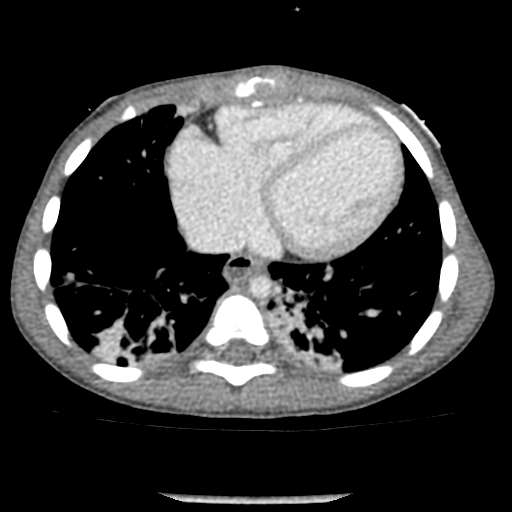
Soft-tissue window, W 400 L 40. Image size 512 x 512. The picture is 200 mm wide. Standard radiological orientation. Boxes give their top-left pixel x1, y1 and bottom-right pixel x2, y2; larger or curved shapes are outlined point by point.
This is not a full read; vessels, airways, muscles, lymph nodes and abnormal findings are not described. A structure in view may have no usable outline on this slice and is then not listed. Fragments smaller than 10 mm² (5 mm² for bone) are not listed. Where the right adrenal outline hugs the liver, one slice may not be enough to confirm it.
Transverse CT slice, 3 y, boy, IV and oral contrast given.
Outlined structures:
- Vertebral canal: x1=222 y1=339 x2=251 y2=366
- Right lung: outline [159, 106, 172, 106, 175, 109, 173, 117, 182, 120, 163, 150, 161, 161, 175, 229, 186, 252, 226, 256, 220, 270, 226, 287, 215, 298, 203, 327, 182, 348, 176, 339, 176, 321, 170, 316, 170, 311, 161, 306, 138, 338, 133, 338, 126, 327, 126, 307, 107, 326, 93, 332, 94, 343, 85, 348, 68, 326, 51, 279, 52, 240, 62, 196, 71, 176, 104, 136, 135, 118, 141, 124, 144, 117]; x1=155 y1=333 x2=167 y2=350; area 39.2 cm²
- Left lung: outline [405, 150, 423, 174, 437, 209, 441, 261, 437, 287, 425, 318, 410, 338, 388, 357, 363, 365, 359, 358, 348, 359, 328, 341, 326, 332, 332, 326, 322, 311, 311, 304, 317, 292, 334, 278, 337, 271, 335, 263, 366, 242, 400, 203, 406, 185] with a hole [376, 278, 374, 287, 364, 290, 359, 298, 355, 287] with a hole [371, 305, 387, 309, 374, 319, 360, 318, 355, 314, 361, 307]; area 20.7 cm²
- Heart: outline [272, 94, 308, 95, 341, 102, 380, 120, 394, 135, 401, 149, 403, 182, 395, 205, 358, 245, 326, 260, 290, 262, 245, 250, 219, 253, 192, 250, 178, 227, 168, 186, 167, 159, 172, 142, 188, 120, 205, 106]; area 50.1 cm²
- Esophagus: x1=223 y1=252 x2=261 y2=283; area 1.4 cm²
- Bone: x1=34 y1=250 x2=50 y2=289; x1=42 y1=197 x2=59 y2=231; x1=45 y1=304 x2=68 y2=343; x1=64 y1=139 x2=90 y2=174; x1=93 y1=364 x2=141 y2=382; x1=122 y1=107 x2=133 y2=120; outline [208, 360, 213, 360, 235, 367, 263, 363, 270, 365, 274, 370, 271, 373, 261, 373, 255, 375, 242, 384, 235, 385, 221, 375, 218, 375, 210, 371, 203, 371, 196, 367, 197, 363]; x1=206 y1=295 x2=268 y2=345; x1=236 y1=83 x2=249 y2=96; x1=341 y1=366 x2=391 y2=386; outline [376, 107, 389, 112, 397, 118, 414, 135, 426, 153, 430, 162, 432, 172, 432, 175, 430, 177, 392, 127, 375, 109]; x1=410 y1=311 x2=441 y2=353; x1=439 y1=201 x2=456 y2=246; x1=439 y1=255 x2=458 y2=300
- Body surface (skin): outline [257, 65, 292, 66, 352, 80, 401, 103, 425, 124, 439, 146, 459, 198, 489, 260, 493, 295, 483, 323, 462, 351, 432, 375, 382, 401, 336, 415, 277, 420, 192, 418, 132, 408, 80, 387, 32, 348, 21, 333, 11, 306, 11, 273, 18, 239, 54, 155, 97, 107, 118, 94, 182, 76]